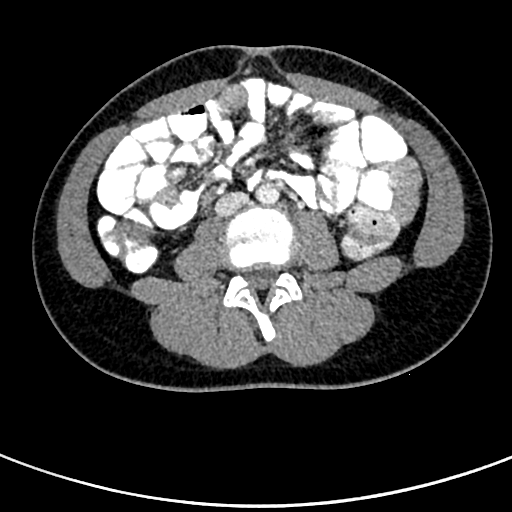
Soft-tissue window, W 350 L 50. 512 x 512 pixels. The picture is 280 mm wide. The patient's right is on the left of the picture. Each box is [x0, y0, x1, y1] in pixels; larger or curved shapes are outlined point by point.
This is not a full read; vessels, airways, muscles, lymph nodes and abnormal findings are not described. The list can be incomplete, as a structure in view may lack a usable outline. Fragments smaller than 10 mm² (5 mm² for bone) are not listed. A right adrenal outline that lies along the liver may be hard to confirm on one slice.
CT, axial slice, 13-year-old male, with contrast.
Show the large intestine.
Outline 133,207 142,211 151,220 158,247 156,261 146,272 141,274 129,271 114,259 102,244 97,230 97,223 102,214 119,217; outline 357,203 392,214 399,222 400,230 394,242 386,250 365,259 350,261 342,255 340,242 346,229 345,212.
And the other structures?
- Small intestine: outline 256,77 279,82 317,100 379,116 393,126 407,142 423,174 419,208 410,224 404,227 394,213 360,201 347,206 339,222 334,223 325,212 306,206 286,183 277,178 259,183 250,193 231,183 212,183 203,191 196,215 172,230 157,227 153,218 137,205 115,214 99,203 96,197 99,172 110,152 130,130 153,118 208,100 233,82
- Bones: outline 237,276 241,277 246,282 245,287 254,300 257,309 264,314 271,323 274,330 274,335 271,339 265,338 256,317 248,309 234,305 227,306 224,303 224,298 230,282 233,278; outline 253,208 275,210 282,214 289,223 292,234 288,247 289,255 282,263 257,261 246,266 237,266 232,262 230,251 236,242 228,238 229,226 238,215; outline 283,274 288,274 294,279 299,288 301,296 298,299 293,299 279,305 274,309 271,309 270,303 276,291 279,288 276,282 279,277
- Skin surface: outline 220,44 244,47 297,44 352,58 410,92 437,117 463,149 477,173 489,208 493,239 491,264 473,314 457,336 436,355 404,373 358,387 286,389 270,386 190,393 137,385 109,375 83,359 56,330 38,293 32,266 34,219 52,169 78,131 125,86 167,60 198,48